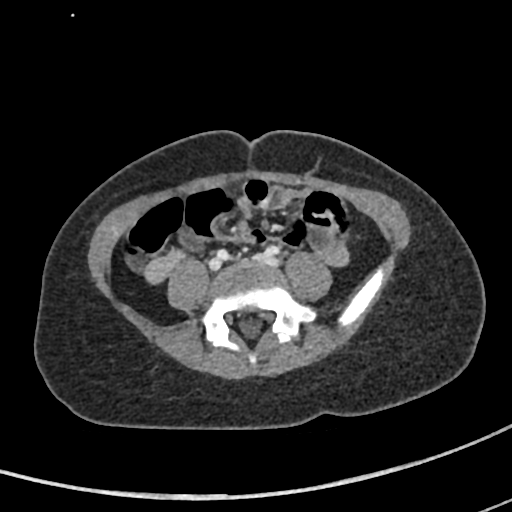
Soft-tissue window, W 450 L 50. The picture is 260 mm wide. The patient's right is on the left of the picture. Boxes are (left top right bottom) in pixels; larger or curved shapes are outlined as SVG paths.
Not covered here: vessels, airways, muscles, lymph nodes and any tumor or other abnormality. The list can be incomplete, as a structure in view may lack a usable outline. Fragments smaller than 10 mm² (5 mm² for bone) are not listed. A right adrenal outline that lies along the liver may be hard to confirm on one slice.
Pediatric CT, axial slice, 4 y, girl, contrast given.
Structures:
Large intestine: outline M212 187L225 189L236 204L234 211L216 220L225 236L254 228L269 237L281 236L298 218L307 228L305 246L293 249L277 241L258 245L203 239L183 224L169 237L163 250L147 261L142 275L134 272L120 248V241L130 225L160 202Z. Small intestine: outline M184 226L188 227L196 238L204 242L205 251L190 253L182 257L176 262L170 274L163 281L157 284H150L145 276V270L148 264L156 258L165 256L170 248L173 246L181 250L184 247V245L176 238L178 233Z; outline M250 178H263L271 184L286 188H321L338 194L351 221L346 239L349 263L342 267L329 265L310 247L308 225L300 217L304 201L301 196L294 197L286 207L280 209L254 207L253 217L247 221L249 228L240 231L237 226L240 217L238 199L243 195L245 181Z. Skeleton at outline M275 287L286 291L296 303L308 308L315 314L311 320H302L298 323L295 335H291L287 341L281 342L278 334L272 330L277 316L276 312L254 304H246L226 311L222 316L228 328L227 338L237 346V349L220 345L215 346L207 338L203 319L217 298L225 299L257 289L268 290Z; (250 356 255 363); outline M379 270H381L382 274L381 283L379 287L363 311L350 323L344 325L340 321V318L359 291Z. The outer skin contour is at outline M214 130L247 136L276 130L322 134L372 155L425 190L463 236L483 281V325L475 352L465 369L436 391L391 409L355 417H322L282 429L174 431L108 427L80 418L61 403L45 383L34 355L42 274L59 230L94 189L124 166L181 138Z.